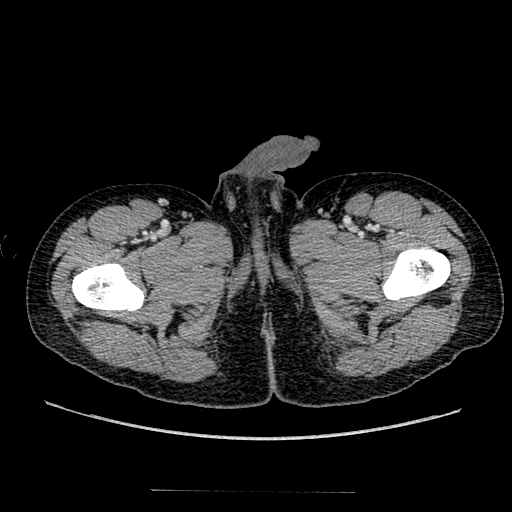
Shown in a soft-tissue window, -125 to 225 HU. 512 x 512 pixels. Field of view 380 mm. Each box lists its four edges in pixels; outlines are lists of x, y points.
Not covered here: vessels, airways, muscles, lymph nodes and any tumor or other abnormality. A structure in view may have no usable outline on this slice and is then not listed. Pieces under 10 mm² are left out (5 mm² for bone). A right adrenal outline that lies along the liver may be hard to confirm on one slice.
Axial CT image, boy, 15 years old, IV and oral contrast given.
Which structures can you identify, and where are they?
Right proximal femur: outline (113, 263) (120, 264) (126, 279) (142, 293) (142, 302) (139, 308) (135, 310) (92, 308) (81, 303) (76, 297) (72, 288) (75, 275) (94, 266). The left proximal femur is at outline (405, 250) (432, 250) (439, 252) (448, 259) (450, 271) (444, 282) (431, 290) (408, 297) (389, 299) (384, 293) (383, 285) (395, 265) (397, 256). Outer skin contour: outline (281, 135) (309, 137) (315, 141) (312, 153) (285, 174) (286, 183) (296, 192) (305, 192) (323, 180) (343, 174) (394, 172) (424, 180) (456, 200) (481, 229) (499, 271) (503, 313) (494, 335) (485, 343) (463, 352) (434, 374) (385, 399) (335, 407) (299, 407) (273, 400) (252, 409) (234, 411) (152, 401) (130, 389) (98, 379) (62, 359) (39, 341) (30, 325) (26, 308) (28, 270) (42, 236) (62, 211) (91, 192) (122, 184) (164, 184) (207, 198) (226, 171) (262, 142).